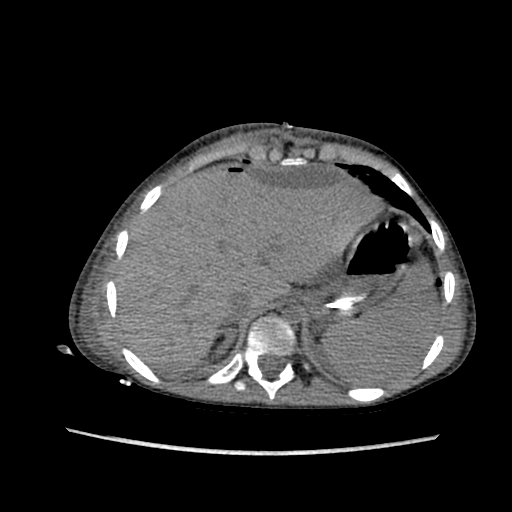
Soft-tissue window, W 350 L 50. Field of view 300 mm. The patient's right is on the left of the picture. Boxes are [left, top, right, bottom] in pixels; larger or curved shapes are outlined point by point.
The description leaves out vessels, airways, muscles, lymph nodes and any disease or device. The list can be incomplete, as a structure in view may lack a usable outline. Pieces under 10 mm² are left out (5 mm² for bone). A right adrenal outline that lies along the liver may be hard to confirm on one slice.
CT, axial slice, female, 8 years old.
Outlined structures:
[{"structure": "liver", "location": ["outline 213,168 230,174 244,174 263,186 276,189 313,188 352,180 371,192 381,202 382,209 318,274 228,322 220,330 206,359 196,369 184,375 165,376 142,361 122,335 117,310 118,280 130,236 150,207 179,182"]},
{"structure": "right adrenal gland", "location": ["outline 231,326 234,327 237,331 235,338 226,352 220,358 217,358 215,357 214,352 218,345 226,336"]},
{"structure": "spinal canal", "location": ["outline 265,355 275,355 281,357 285,363 282,370 274,375 266,375 260,369 258,364 259,358"]},
{"structure": "stomach", "location": ["outline 389,213 402,217 423,235 421,247 398,284 386,297 357,315 331,322 313,319 304,303 304,294 312,288 328,285 358,234 377,218"]},
{"structure": "spleen", "location": ["outline 420,256 425,257 431,266 439,304 435,334 420,364 407,377 386,385 359,386 338,378 322,359 322,335 336,322 360,316 391,295"]},
{"structure": "left lung", "location": ["outline 354,167 370,168 374,170 376,173 379,173 382,176 384,176 390,182 392,182 413,201 413,203 423,215 427,224 425,226 423,225 409,211 394,205 392,203 393,201 389,199 386,195 382,195 373,191 370,185 362,178 363,174 370,177 372,174 363,169 360,169 358,172 356,172 353,169"]},
{"structure": "skeleton", "location": ["[107, 282, 116, 315]", "[116, 231, 127, 256]", "outline 124,350 128,350 138,358 150,370 157,379 157,381 153,381 145,377 132,367 126,359 123,352", "[141, 187, 160, 209]", "outline 238,354 240,356 241,366 229,380 221,383 213,383 209,380 214,374 228,365", "outline 251,333 253,333 252,336 261,344 263,350 261,353 257,355 256,360 257,366 261,373 260,378 262,380 270,383 279,380 280,374 287,365 290,366 292,371 292,377 275,390 272,398 270,397 268,391 248,371 250,366 246,359 246,352", "outline 366,388 380,389 382,393 378,397 367,401 358,400 350,395 350,392 352,390", "[392, 174, 409, 192]", "[423, 336, 443, 367]", "[431, 222, 443, 248]", "[444, 273, 454, 301]"]},
{"structure": "outer skin contour", "location": ["outline 248,122 291,124 364,140 388,154 411,177 447,227 465,267 475,303 473,342 467,356 452,373 424,389 382,405 333,411 274,411 205,405 159,395 136,387 119,375 108,373 81,353 68,331 70,299 92,249 120,205 159,166 193,140 220,128"]}]